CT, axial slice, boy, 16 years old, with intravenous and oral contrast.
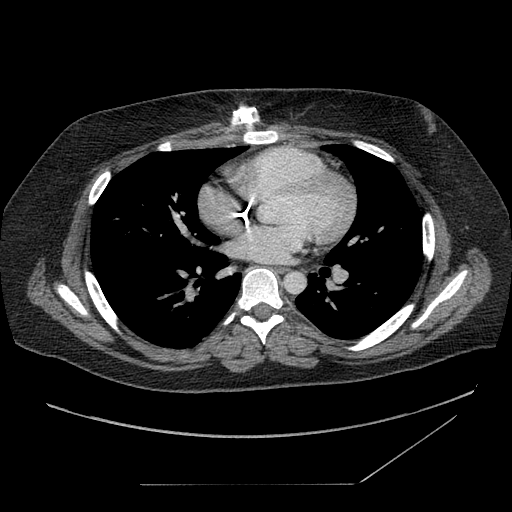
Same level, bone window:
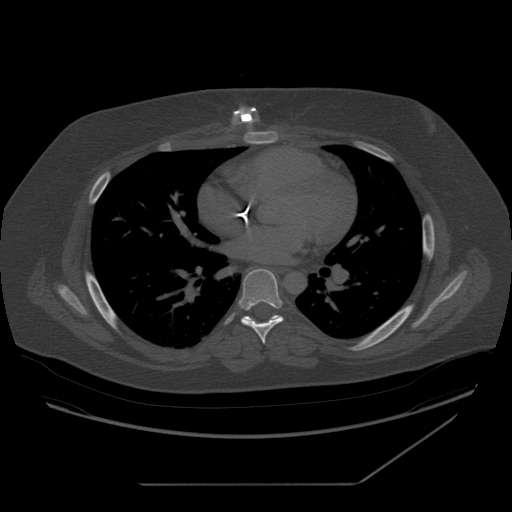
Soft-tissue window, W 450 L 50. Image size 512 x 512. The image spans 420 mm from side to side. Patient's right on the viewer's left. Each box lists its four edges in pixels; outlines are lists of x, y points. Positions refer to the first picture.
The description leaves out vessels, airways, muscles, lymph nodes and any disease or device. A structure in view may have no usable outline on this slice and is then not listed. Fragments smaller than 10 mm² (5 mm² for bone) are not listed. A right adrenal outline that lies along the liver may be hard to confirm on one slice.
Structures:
| Label | Position |
|---|---|
| Spinal canal | left=254, top=303, right=270, bottom=319 |
| Right lung | outline (237, 146) (244, 149) (216, 167) (197, 192) (198, 219) (219, 239) (218, 243) (207, 244) (197, 238) (183, 221) (186, 213) (169, 208) (179, 233) (192, 245) (206, 247) (227, 258) (228, 263) (214, 277) (220, 280) (239, 274) (237, 294) (215, 326) (193, 346) (175, 348) (152, 343) (119, 318) (96, 278) (90, 253) (94, 205) (115, 175) (152, 152) with a hole (175, 192) (179, 195) (174, 202) (171, 196) with a hole (198, 265) (202, 268) (199, 276) (195, 273) with a hole (177, 269) (184, 269) (196, 277) (194, 284) (200, 287) (200, 292) (192, 302) (174, 307) (183, 298) (182, 288) (187, 282) (176, 273) |
| Left lung | outline (332, 144) (346, 144) (392, 164) (403, 178) (421, 216) (421, 269) (411, 293) (374, 329) (348, 339) (328, 335) (296, 305) (297, 297) (308, 286) (308, 276) (318, 275) (321, 268) (329, 269) (324, 282) (324, 291) (328, 293) (345, 289) (345, 282) (350, 276) (339, 263) (326, 265) (324, 262) (327, 254) (351, 227) (358, 209) (358, 194) (352, 174) (341, 158) (325, 149) with a hole (358, 233) (369, 239) (362, 244) (357, 242) (347, 246) (347, 241) with a hole (327, 295) (336, 305) (336, 310) (324, 300) |
| Heart | outline (268, 144) (291, 144) (325, 152) (337, 158) (349, 172) (355, 189) (356, 211) (342, 237) (325, 253) (293, 263) (256, 261) (241, 255) (202, 221) (198, 202) (205, 182) (240, 153) |
| Esophagus | left=278, top=266, right=290, bottom=274 |
| Bones | outline (61, 286) (65, 286) (77, 298) (86, 312) (84, 314) (78, 311) (62, 297) (58, 291) (58, 289); outline (86, 274) (90, 274) (93, 276) (105, 300) (113, 311) (115, 315) (114, 328) (106, 321) (96, 307) (86, 284); outline (106, 172) (109, 174) (109, 178) (97, 199) (92, 203) (90, 202) (89, 197) (90, 191) (97, 179); left=160, top=143, right=169, bottom=149; left=226, top=316, right=232, bottom=322; left=238, top=268, right=281, bottom=309; outline (275, 314) (281, 316) (283, 319) (268, 331) (265, 336) (265, 341) (263, 342) (257, 333) (250, 326) (245, 325) (241, 321) (244, 316) (249, 316) (257, 322) (265, 322); left=246, top=129, right=277, bottom=143; outline (407, 306) (411, 306) (412, 308) (408, 316) (388, 336) (379, 342) (363, 349) (352, 348) (396, 313); outline (358, 142) (374, 146) (382, 150) (392, 159) (385, 159) (367, 151) (359, 147) (357, 145); outline (462, 272) (465, 272) (465, 275) (456, 291) (450, 297) (440, 301) (432, 309) (425, 319) (418, 325) (414, 326) (413, 324) (423, 315) (430, 304) (444, 290) (448, 284); left=423, top=215, right=434, bottom=257 |
| Skin surface | outline (219, 88) (366, 90) (414, 100) (437, 114) (479, 163) (509, 215) (510, 289) (494, 343) (486, 349) (425, 367) (363, 381) (211, 393) (171, 393) (133, 387) (22, 347) (12, 332) (1, 290) (1, 221) (8, 201) (36, 161) (66, 127) (89, 114) (174, 94) |